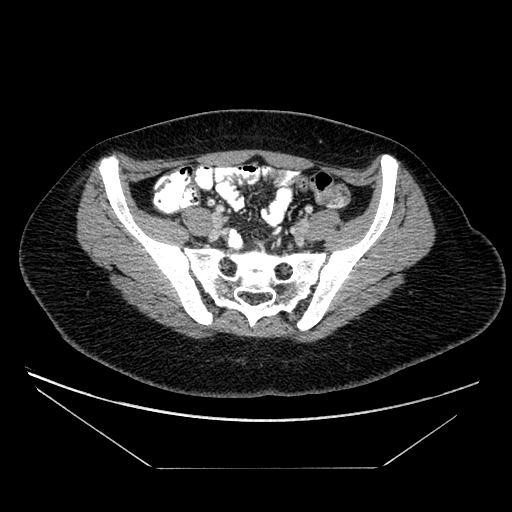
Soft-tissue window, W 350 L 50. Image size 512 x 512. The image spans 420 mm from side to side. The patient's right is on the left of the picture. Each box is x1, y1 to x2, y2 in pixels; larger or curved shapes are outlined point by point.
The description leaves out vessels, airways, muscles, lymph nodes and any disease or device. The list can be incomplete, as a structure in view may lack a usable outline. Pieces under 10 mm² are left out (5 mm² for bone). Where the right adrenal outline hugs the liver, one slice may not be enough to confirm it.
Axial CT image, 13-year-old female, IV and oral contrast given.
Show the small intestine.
Outline [249, 163, 300, 172, 291, 185, 293, 194, 280, 224, 280, 229, 276, 233, 273, 231, 274, 228, 260, 215, 260, 210, 276, 196, 278, 188, 273, 180, 260, 178, 250, 185, 240, 183, 238, 188, 245, 204, 238, 211, 232, 209, 213, 188, 204, 189, 195, 180, 194, 174, 198, 164, 230, 167]; x1=227 y1=228 x2=242 y2=249.
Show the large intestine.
At x1=153 y1=164 x2=200 y2=214; x1=296 y1=170 x2=351 y2=209.
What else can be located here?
Bones: outline [111, 157, 117, 161, 118, 177, 129, 213, 148, 237, 177, 246, 183, 254, 185, 248, 218, 250, 223, 255, 217, 267, 228, 278, 232, 278, 238, 269, 231, 257, 233, 255, 256, 252, 284, 258, 297, 253, 324, 253, 325, 259, 317, 271, 317, 278, 309, 286, 309, 293, 300, 298, 291, 310, 281, 309, 264, 315, 250, 325, 240, 310, 216, 303, 189, 261, 188, 273, 212, 317, 208, 324, 196, 321, 182, 305, 172, 283, 113, 210, 99, 169, 102, 161] with a hole [281, 261, 286, 261, 293, 269, 287, 280, 278, 280, 272, 269] with a hole [241, 290, 268, 291, 273, 297, 268, 302, 251, 306, 236, 295]; outline [384, 155, 390, 156, 397, 164, 393, 205, 389, 220, 375, 241, 352, 266, 348, 277, 338, 288, 321, 318, 311, 327, 303, 330, 298, 327, 298, 322, 310, 305, 320, 281, 320, 273, 330, 256, 335, 251, 358, 243, 373, 223, 381, 196, 381, 160]
Skin surface: outline [229, 109, 313, 114, 380, 134, 412, 151, 456, 199, 469, 221, 488, 238, 501, 258, 506, 279, 505, 296, 493, 321, 469, 341, 368, 385, 327, 393, 262, 395, 244, 399, 206, 399, 171, 393, 106, 367, 67, 343, 27, 288, 20, 271, 20, 241, 36, 206, 68, 168, 96, 144, 173, 118]